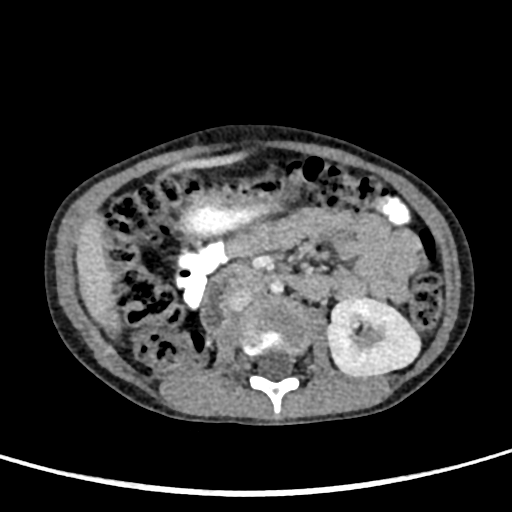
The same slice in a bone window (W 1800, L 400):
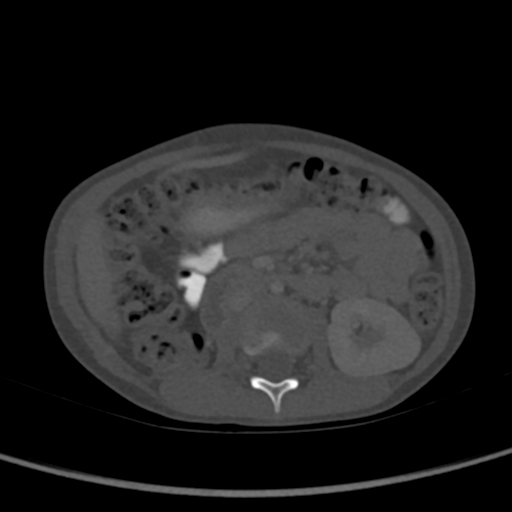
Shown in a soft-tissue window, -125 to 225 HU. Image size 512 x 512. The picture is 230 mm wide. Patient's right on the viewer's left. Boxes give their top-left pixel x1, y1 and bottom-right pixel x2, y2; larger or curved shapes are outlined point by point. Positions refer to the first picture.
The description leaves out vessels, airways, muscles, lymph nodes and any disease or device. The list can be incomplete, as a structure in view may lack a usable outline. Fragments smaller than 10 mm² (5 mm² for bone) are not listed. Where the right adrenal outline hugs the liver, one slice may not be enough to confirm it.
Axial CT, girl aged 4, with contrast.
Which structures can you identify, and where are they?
Liver: outline [93, 216, 97, 216, 100, 220, 100, 241, 109, 288, 114, 309, 121, 322, 122, 339, 118, 342, 109, 339, 101, 330, 89, 313, 80, 290, 76, 249, 77, 236, 80, 227]; outline [240, 150, 247, 150, 247, 155, 242, 159, 230, 163, 198, 167, 185, 167, 172, 171, 164, 171, 171, 165, 182, 160, 219, 156]; 7.8 cm²
Large intestine: outline [185, 170, 210, 175, 217, 185, 189, 199, 179, 212, 173, 234, 162, 243, 144, 247, 142, 255, 150, 269, 176, 291, 187, 322, 204, 338, 208, 360, 202, 369, 196, 371, 163, 373, 151, 370, 130, 350, 106, 262, 101, 210, 113, 196, 153, 178]; outline [309, 154, 316, 154, 356, 172, 371, 174, 386, 183, 391, 188, 391, 193, 378, 198, 364, 211, 308, 204, 303, 200, 302, 191, 283, 175, 282, 170, 289, 160, 303, 158]; outline [423, 226, 427, 226, 432, 231, 437, 241, 438, 267, 444, 286, 442, 315, 436, 329, 428, 337, 423, 336, 412, 324, 409, 311, 412, 279, 417, 274, 425, 271, 429, 265, 417, 231]; 39.5 cm²
Small intestine: outline [391, 196, 398, 197, 413, 213, 414, 231, 427, 261, 427, 265, 411, 277, 407, 302, 401, 307, 366, 295, 315, 302, 297, 293, 288, 284, 290, 272, 329, 273, 345, 267, 339, 256, 315, 240, 302, 241, 286, 251, 245, 257, 220, 265, 207, 278, 195, 311, 188, 307, 174, 281, 175, 259, 182, 251, 198, 248, 302, 206, 366, 213, 379, 200]; 29.9 cm²
Stomach: outline [271, 174, 280, 176, 300, 193, 298, 200, 288, 209, 219, 235, 192, 238, 180, 232, 178, 222, 182, 213, 187, 204, 197, 196, 234, 182]; 9.6 cm²
Duodenum: outline [234, 264, 255, 268, 261, 270, 264, 274, 260, 283, 254, 287, 245, 283, 236, 283, 229, 288, 226, 296, 226, 304, 233, 319, 219, 335, 213, 337, 206, 332, 200, 321, 200, 309, 204, 292, 209, 282, 219, 271]; 4.5 cm²
Spinal canal: x1=258 y1=350 x2=293 y2=381
Left kidney: outline [352, 297, 383, 302, 397, 311, 412, 327, 419, 337, 421, 348, 410, 363, 398, 369, 365, 376, 350, 375, 336, 365, 328, 342, 328, 326, 334, 307]; 11.6 cm²
Bones: x1=245 y1=333 x2=278 y2=354; outline [253, 376, 259, 376, 275, 383, 280, 382, 286, 378, 295, 378, 298, 381, 298, 385, 295, 389, 287, 391, 281, 397, 280, 409, 278, 412, 276, 412, 274, 410, 274, 404, 269, 396, 260, 389, 252, 387, 250, 383, 250, 378]
Skin surface: outline [230, 124, 290, 126, 365, 148, 420, 178, 443, 199, 459, 222, 473, 265, 473, 306, 469, 323, 457, 348, 443, 366, 399, 403, 363, 417, 302, 425, 247, 426, 181, 421, 150, 411, 115, 391, 89, 371, 60, 337, 46, 298, 44, 254, 50, 224, 63, 200, 89, 177, 134, 154, 185, 134]